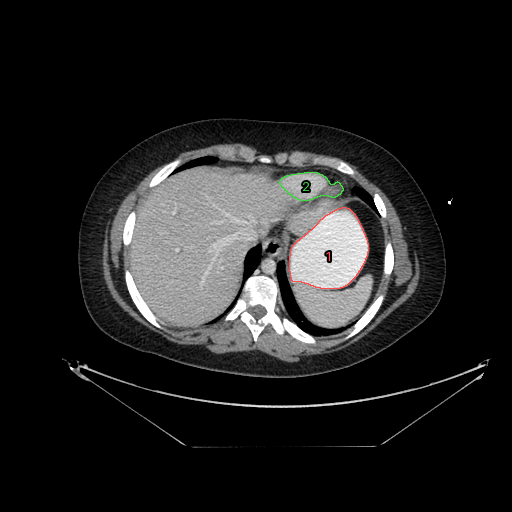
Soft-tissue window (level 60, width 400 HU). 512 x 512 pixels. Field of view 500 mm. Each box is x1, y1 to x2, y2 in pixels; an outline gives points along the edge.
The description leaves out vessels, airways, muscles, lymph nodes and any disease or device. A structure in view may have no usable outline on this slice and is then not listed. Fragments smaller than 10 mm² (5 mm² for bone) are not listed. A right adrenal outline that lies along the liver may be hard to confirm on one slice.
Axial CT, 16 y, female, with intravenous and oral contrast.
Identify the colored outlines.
1: stomach
2: heart
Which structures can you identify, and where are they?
Vertebral canal: outline [256, 305, 262, 306, 266, 311, 266, 313, 260, 318, 255, 318, 250, 312, 250, 309]
Right lung: outline [206, 156, 212, 157, 213, 160, 210, 163, 190, 165, 192, 161]; outline [257, 246, 261, 248, 259, 262, 253, 271, 246, 276, 244, 274, 244, 262, 246, 259, 246, 255]; area 4.8 cm²
Left lung: outline [280, 263, 283, 265, 289, 289, 301, 313, 301, 317, 293, 317, 288, 312, 284, 304, 282, 292, 280, 290, 280, 282, 278, 280, 277, 271, 278, 265]; outline [357, 188, 364, 190, 371, 197, 372, 203, 367, 203, 355, 191]; area 6.5 cm²
Heart: outline [304, 172, 317, 172, 322, 174, 331, 184, 337, 181, 339, 182, 343, 190, 335, 197, 321, 195, 309, 200, 297, 199, 289, 194, 280, 185, 279, 181, 284, 176]; area 12.5 cm²
Esophagus: outline [270, 237, 279, 238, 282, 245, 281, 252, 276, 256, 268, 256, 262, 250, 263, 242]; area 3.2 cm²
Liver: outline [197, 168, 225, 176, 246, 175, 265, 182, 273, 181, 294, 203, 284, 216, 269, 223, 262, 238, 244, 251, 239, 284, 230, 302, 207, 321, 179, 327, 163, 320, 147, 303, 135, 283, 130, 254, 144, 200, 164, 181]; outline [327, 210, 329, 211, 322, 215, 301, 235, 297, 234, 294, 231, 292, 227, 296, 223, 310, 216]; area 164.8 cm²
Spleen: outline [367, 274, 371, 275, 372, 284, 365, 304, 355, 317, 336, 327, 325, 327, 311, 320, 302, 309, 293, 289, 294, 285, 299, 284, 322, 291, 345, 290, 353, 287, 362, 276]; area 23.5 cm²
Stomach: outline [342, 207, 349, 208, 355, 214, 368, 243, 367, 256, 356, 276, 340, 288, 320, 288, 292, 281, 289, 271, 292, 245, 325, 215]; area 45.3 cm²
Bone: outline [131, 213, 135, 214, 135, 222, 131, 240, 126, 244, 123, 241, 123, 229, 125, 222]; outline [127, 272, 131, 275, 139, 294, 149, 308, 156, 323, 159, 326, 158, 327, 150, 322, 142, 314, 132, 299, 126, 283]; outline [176, 160, 178, 162, 174, 168, 159, 183, 151, 186, 150, 182, 152, 178, 161, 169]; outline [239, 300, 243, 300, 246, 303, 246, 307, 244, 310, 250, 314, 255, 320, 254, 321, 251, 319, 249, 321, 252, 324, 254, 323, 256, 325, 263, 327, 263, 329, 258, 334, 256, 340, 254, 340, 251, 330, 242, 321, 241, 312, 232, 320, 226, 318, 236, 306]; outline [253, 276, 265, 276, 273, 280, 277, 289, 275, 295, 274, 313, 282, 324, 286, 319, 303, 332, 311, 336, 313, 342, 303, 342, 291, 335, 285, 328, 282, 333, 278, 333, 269, 322, 265, 324, 258, 321, 267, 313, 267, 310, 260, 303, 252, 305, 249, 302, 251, 297, 249, 291, 246, 288, 246, 283, 248, 279]; x1=262 y1=158 x2=269 y2=161; x1=338 y1=163 x2=352 y2=173; outline [380, 296, 382, 297, 381, 303, 372, 318, 359, 331, 349, 336, 355, 329, 356, 323]; outline [376, 194, 384, 203, 386, 209, 385, 216, 383, 216, 379, 212, 374, 202, 374, 197]; outline [388, 244, 392, 248, 394, 263, 391, 271, 389, 273, 386, 273, 384, 270, 384, 263, 385, 251]
Body surface (skin): outline [212, 118, 321, 124, 366, 138, 392, 154, 425, 196, 443, 241, 445, 281, 441, 297, 431, 314, 375, 355, 342, 369, 305, 377, 249, 377, 210, 371, 139, 351, 104, 333, 88, 313, 78, 273, 80, 223, 94, 187, 123, 154, 146, 138, 174, 126]